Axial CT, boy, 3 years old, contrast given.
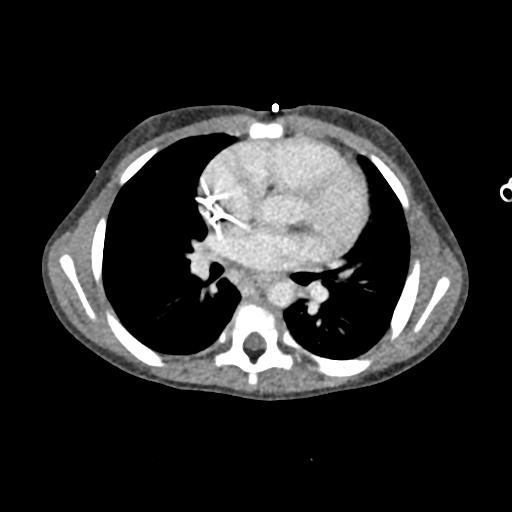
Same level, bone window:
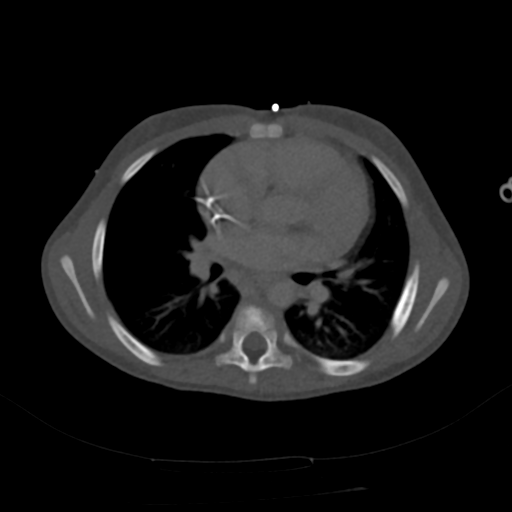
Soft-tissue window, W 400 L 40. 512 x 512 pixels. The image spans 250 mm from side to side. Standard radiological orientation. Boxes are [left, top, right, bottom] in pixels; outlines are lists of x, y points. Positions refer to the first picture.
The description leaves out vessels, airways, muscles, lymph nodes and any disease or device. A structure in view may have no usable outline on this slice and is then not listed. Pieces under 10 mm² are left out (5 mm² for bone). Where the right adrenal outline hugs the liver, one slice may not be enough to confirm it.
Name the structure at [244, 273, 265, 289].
Esophagus.
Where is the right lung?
Outline 214,132 229,134 235,141 207,164 199,178 195,199 207,233 194,244 189,256 190,269 204,279 212,263 220,264 241,298 231,319 211,345 190,355 164,354 133,336 106,297 102,257 108,213 120,188 156,153 179,139.
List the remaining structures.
- Vertebral canal: [244, 332, 265, 349]
- Left lung: outline 364,159 377,169 399,202 409,239 409,257 399,296 382,335 363,352 341,359 306,348 292,334 284,313 295,304 301,305 303,308 299,314 315,318 313,324 318,329 322,325 320,311 332,293 329,283 347,286 355,272 372,261 354,261 352,257 370,232 375,217 374,189 362,162 with a hole 357,279 369,279 366,286 378,292 366,292 355,283
- Heart: outline 284,138 319,140 337,149 357,167 366,190 365,221 348,249 328,261 281,268 248,265 229,257 214,245 198,200 200,179 218,154 239,142
- Bone: outline 63,256 68,256 73,263 77,282 91,309 92,315 90,315 87,312 76,288 62,267 60,260; [92, 221, 105, 276]; outline 109,317 115,319 132,337 154,353 159,359 160,363 158,365 151,365 135,356 115,335 108,322; outline 149,151 153,151 153,154 129,178 123,180 122,175 126,169 135,160; outline 248,305 260,308 272,317 273,327 277,334 277,348 291,360 291,364 287,368 270,367 259,371 255,375 254,382 250,381 250,375 239,366 229,363 218,364 216,362 218,356 232,347 232,334 236,324 236,317 240,309 with a hole 252,331 259,332 266,341 266,350 255,363 249,361 242,349 244,338; [250, 124, 281, 137]; [284, 334, 294, 345]; [317, 358, 368, 375]; outline 374,158 380,160 399,181 407,199 407,202 405,204 400,200 382,174 374,162; outline 416,266 418,266 419,268 419,278 415,301 404,326 396,335 394,335 392,329 392,317 406,282; outline 443,278 445,278 448,281 448,286 445,292 433,306 421,326 419,328 416,328 419,320 432,298 438,282
- Body surface (skin): outline 212,104 243,106 256,111 318,104 335,106 382,124 403,145 445,217 467,268 465,302 453,328 436,349 398,375 372,385 300,399 264,401 179,389 143,379 91,351 62,324 52,308 42,278 44,251 54,231 114,147 135,126 170,110